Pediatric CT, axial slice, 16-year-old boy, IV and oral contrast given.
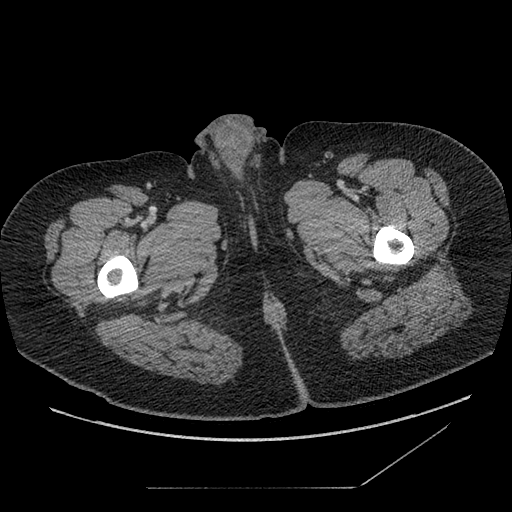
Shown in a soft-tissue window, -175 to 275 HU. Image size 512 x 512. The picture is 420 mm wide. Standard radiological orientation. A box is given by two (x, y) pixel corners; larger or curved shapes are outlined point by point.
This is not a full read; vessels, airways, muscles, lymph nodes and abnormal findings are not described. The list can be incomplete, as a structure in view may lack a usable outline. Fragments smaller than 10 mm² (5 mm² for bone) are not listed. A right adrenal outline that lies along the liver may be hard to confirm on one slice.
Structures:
The right proximal femur is at outline (120, 255) (126, 256) (130, 261) (137, 278) (137, 287) (127, 293) (108, 297) (102, 294) (98, 289) (97, 274) (108, 260). Other bones: outline (385, 226) (395, 227) (411, 240) (414, 246) (414, 251) (412, 256) (405, 263) (383, 263) (375, 258) (373, 253) (374, 241) (377, 233) (381, 228). Skin surface at outline (227, 114) (245, 115) (277, 139) (306, 122) (401, 122) (441, 132) (474, 152) (497, 177) (510, 222) (510, 290) (499, 332) (489, 354) (454, 373) (390, 397) (347, 407) (309, 407) (282, 417) (247, 421) (172, 419) (130, 411) (66, 383) (27, 359) (20, 352) (12, 332) (1, 290) (0, 271) (1, 227) (20, 198) (42, 178) (75, 164) (117, 160) (156, 151) (187, 158) (193, 153) (200, 132).